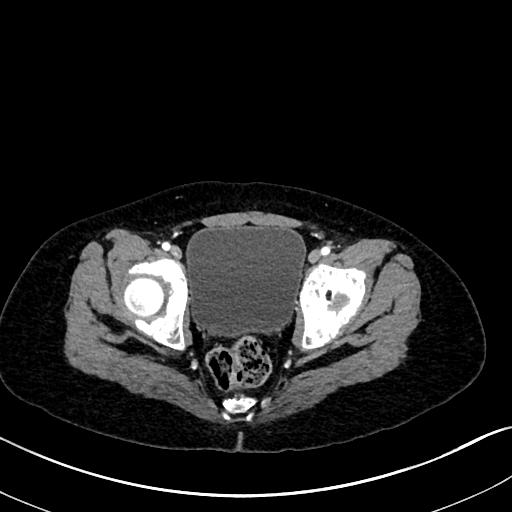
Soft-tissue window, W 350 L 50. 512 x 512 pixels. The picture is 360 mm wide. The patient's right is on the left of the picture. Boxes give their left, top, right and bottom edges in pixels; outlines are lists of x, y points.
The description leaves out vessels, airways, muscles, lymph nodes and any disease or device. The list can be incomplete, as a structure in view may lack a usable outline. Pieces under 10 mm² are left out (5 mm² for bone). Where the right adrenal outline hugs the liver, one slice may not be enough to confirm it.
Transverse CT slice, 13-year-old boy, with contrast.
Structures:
Bladder: outline (240, 226) (289, 229) (303, 242) (305, 255) (292, 315) (281, 329) (272, 333) (250, 331) (233, 336) (217, 335) (202, 328) (193, 318) (186, 257) (189, 241) (206, 228); area 55.9 cm²
Rectum: outline (243, 336) (252, 336) (258, 341) (269, 356) (272, 366) (271, 372) (266, 380) (258, 386) (237, 388) (228, 393) (223, 392) (216, 386) (212, 375) (206, 367) (206, 354) (215, 347) (229, 349); area 13.3 cm²
Head of the right femur: left=124, top=278, right=163, bottom=315; area 5.9 cm²
Remaining bones: outline (165, 259) (171, 260) (179, 266) (187, 289) (187, 298) (181, 324) (183, 346) (180, 349) (166, 345) (140, 329) (136, 324) (136, 319) (126, 312) (128, 309) (134, 314) (142, 316) (143, 320) (148, 324) (166, 314) (168, 300) (172, 293) (171, 284) (159, 275) (133, 273) (131, 271) (138, 264); left=224, top=398, right=253, bottom=409; left=224, top=414, right=228, bottom=419; left=246, top=414, right=251, bottom=420; outline (322, 264) (361, 271) (364, 274) (364, 292) (355, 312) (332, 337) (322, 345) (305, 347) (303, 345) (304, 314) (300, 294) (310, 274)
Body surface (skin): outline (203, 181) (267, 182) (312, 190) (374, 212) (413, 234) (455, 271) (473, 300) (485, 337) (485, 358) (478, 375) (448, 401) (392, 429) (327, 447) (278, 453) (180, 451) (132, 445) (63, 423) (21, 401) (3, 386) (0, 381) (1, 305) (39, 247) (57, 231) (78, 220) (168, 188)